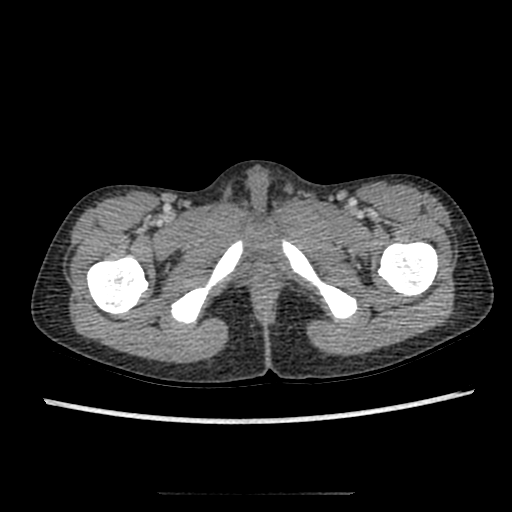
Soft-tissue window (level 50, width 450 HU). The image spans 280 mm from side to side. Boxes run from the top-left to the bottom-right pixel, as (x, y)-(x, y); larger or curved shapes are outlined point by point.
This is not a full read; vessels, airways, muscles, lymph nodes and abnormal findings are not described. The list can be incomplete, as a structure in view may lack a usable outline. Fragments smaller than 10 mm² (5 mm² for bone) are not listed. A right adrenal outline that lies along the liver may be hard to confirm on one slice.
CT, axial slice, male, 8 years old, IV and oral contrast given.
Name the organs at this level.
Right proximal femur and left proximal femur.
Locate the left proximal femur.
At (378, 242)-(436, 294).
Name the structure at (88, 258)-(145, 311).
Right proximal femur.
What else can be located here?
- Other bones: (171, 287)-(207, 323); outline (238, 241) (241, 242) (242, 251) (233, 269) (224, 276) (221, 279) (222, 280) (218, 280) (212, 285) (209, 285) (210, 279) (216, 265) (228, 248); outline (285, 241) (295, 246) (304, 255) (320, 282) (337, 288) (355, 300) (356, 309) (350, 316) (345, 318) (335, 317) (320, 293) (320, 288) (312, 281) (293, 270) (290, 261) (283, 250) (282, 244)
- Skin surface: outline (253, 160) (280, 164) (319, 183) (384, 174) (412, 174) (441, 187) (465, 214) (485, 258) (493, 288) (491, 306) (485, 317) (473, 328) (445, 343) (375, 371) (327, 379) (287, 379) (267, 375) (227, 383) (182, 383) (137, 375) (74, 353) (41, 332) (32, 315) (36, 278) (54, 235) (79, 200) (97, 189) (114, 185) (194, 190) (207, 185) (230, 167)